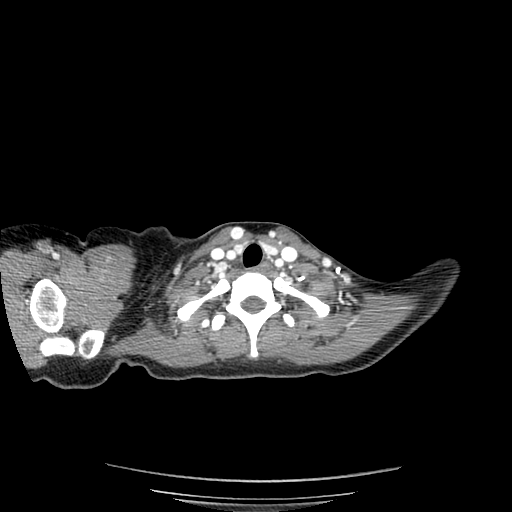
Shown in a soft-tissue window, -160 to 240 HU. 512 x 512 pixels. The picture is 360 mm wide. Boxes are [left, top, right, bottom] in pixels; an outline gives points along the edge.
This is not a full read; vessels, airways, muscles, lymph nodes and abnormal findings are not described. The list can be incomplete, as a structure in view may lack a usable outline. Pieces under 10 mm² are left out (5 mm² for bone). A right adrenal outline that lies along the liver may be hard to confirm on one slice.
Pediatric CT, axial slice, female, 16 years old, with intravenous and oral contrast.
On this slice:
- Spinal canal: [242, 297, 263, 312]
- Esophagus: [254, 261, 270, 272]
- Skeleton: [29, 279, 66, 332]; [40, 337, 74, 355]; [78, 329, 103, 359]; outline 223,278 227,280 230,286 228,290 212,298 204,299 188,320 183,321 178,317 177,311 182,306 192,299 204,297 211,290 213,285 217,285 219,288 224,288 226,286 226,281; [202, 320, 209, 326]; [211, 313, 224, 330]; outline 246,272 260,273 271,281 272,284 276,277 285,283 285,293 277,290 273,286 271,287 274,301 281,307 272,314 259,329 256,336 256,348 258,353 254,357 250,354 251,343 247,328 238,317 227,311 225,307 230,303 232,282 with a hole 250,295 256,295 267,303 265,307 257,313 251,314 240,307 240,302; [284, 314, 294, 326]; outline 298,292 312,295 326,304 329,307 327,315 322,318 318,317 315,310 309,304 300,297 291,295 290,293 294,294
- Outer skin contour: outline 229,222 282,224 355,272 375,280 404,278 442,259 452,260 457,265 458,274 442,304 422,325 381,359 350,373 241,379 161,379 139,367 124,366 102,383 84,389 58,387 31,375 18,350 1,296 1,231 19,224 44,224 83,236 101,227 129,230 161,227 179,236 193,237